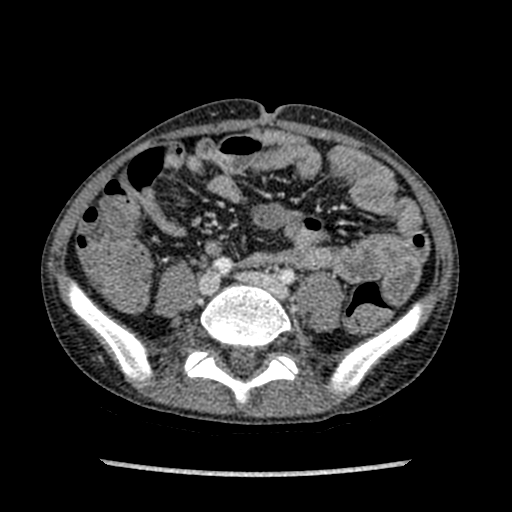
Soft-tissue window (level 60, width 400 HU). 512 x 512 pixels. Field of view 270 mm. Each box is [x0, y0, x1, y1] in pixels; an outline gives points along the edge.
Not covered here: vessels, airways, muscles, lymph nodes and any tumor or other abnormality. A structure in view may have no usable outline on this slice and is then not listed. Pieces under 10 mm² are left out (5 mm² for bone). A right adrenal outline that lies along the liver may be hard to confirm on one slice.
Axial CT image, 12 y, boy, with intravenous contrast.
Structures:
[{"structure": "large intestine", "location": ["outline 83,231 101,238 134,239 147,249 152,258 153,271 149,301 143,311 135,314 124,312 93,288 82,269 75,246 77,236", "outline 369,281 374,281 378,284 383,297 395,308 395,311 393,316 376,330 363,335 355,335 344,329 341,321 342,313 353,287 357,284"], "area": "18.6 cm²"},
{"structure": "small intestine", "location": ["outline 254,127 275,128 306,138 321,157 316,175 310,179 299,177 293,163 264,172 234,169 231,176 247,200 234,202 206,188 211,179 224,171 209,159 204,160 205,173 202,175 184,163 177,169 164,167 153,183 153,192 164,215 185,228 185,235 172,235 162,230 143,207 140,209 139,229 134,235 105,236 88,228 78,230 83,211 101,197 104,185 145,146 180,141 186,151 193,154 196,142 202,138 219,142 229,134 243,133", "[204, 239, 220, 258]", "outline 338,145 359,149 385,164 398,185 395,195 408,196 421,208 422,228 430,248 415,289 398,305 386,297 382,283 377,279 349,283 330,269 299,269 288,263 243,269 235,267 237,262 254,252 272,253 292,246 281,229 263,229 253,223 250,210 261,203 274,202 318,217 332,246 344,246 370,234 396,231 391,217 356,207 348,194 349,185 329,175 327,152"], "area": "67.0 cm²"},
{"structure": "bones", "location": ["outline 73,285 108,319 131,334 140,343 149,366 149,374 140,371 138,375 133,377 123,370 116,354 104,337 73,308 69,295", "outline 194,352 206,352 206,358 213,358 214,363 218,368 234,380 242,383 250,382 261,374 268,368 270,362 277,359 279,356 289,358 295,364 297,372 294,374 293,379 275,379 250,387 245,393 245,399 240,401 237,399 234,391 224,383 200,376 190,377 187,374 185,364 188,357", "outline 237,286 255,287 267,292 287,316 289,329 281,331 267,343 253,346 226,343 214,337 202,324 202,314 215,297 226,289", "outline 416,305 419,306 420,312 415,328 407,336 382,353 369,366 357,383 346,391 335,387 332,379 342,361 356,348 397,323"]},
{"structure": "skin surface", "location": ["outline 233,98 272,107 307,104 354,121 385,142 424,179 449,218 459,261 457,294 449,324 437,351 422,372 378,405 301,425 238,426 187,419 146,409 109,392 76,366 54,333 42,294 41,260 48,234 73,193 104,162 163,121 202,104"]}]